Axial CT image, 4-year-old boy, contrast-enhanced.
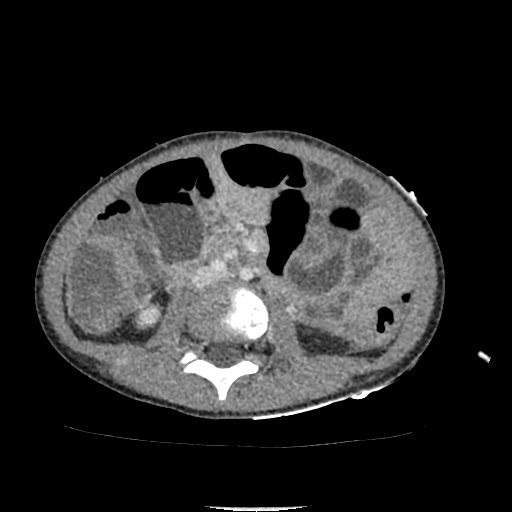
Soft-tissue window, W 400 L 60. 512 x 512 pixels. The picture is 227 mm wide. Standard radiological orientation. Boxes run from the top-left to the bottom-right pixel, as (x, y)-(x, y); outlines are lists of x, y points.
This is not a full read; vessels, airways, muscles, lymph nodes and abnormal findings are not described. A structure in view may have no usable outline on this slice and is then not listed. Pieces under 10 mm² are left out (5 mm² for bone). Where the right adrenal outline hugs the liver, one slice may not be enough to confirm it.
Outlined structures:
- Small intestine: outline (243, 142) (258, 142) (296, 153) (350, 174) (366, 184) (399, 219) (413, 240) (418, 256) (413, 285) (371, 306) (348, 336) (343, 337) (301, 321) (292, 302) (265, 288) (257, 267) (234, 261) (238, 252) (236, 247) (229, 247) (221, 257) (196, 267) (185, 284) (171, 284) (156, 230) (134, 191) (134, 180) (155, 164)
- Large intestine: outline (128, 185) (154, 230) (165, 265) (165, 277) (148, 298) (123, 315) (112, 330) (103, 335) (93, 335) (77, 325) (67, 309) (68, 258) (82, 228); outline (405, 291) (411, 291) (412, 296) (401, 324) (392, 338) (381, 347) (368, 350) (358, 350) (354, 348) (350, 343) (350, 336) (367, 312) (374, 306) (391, 300)
- Right kidney: (135, 305)-(160, 327)
- Bones: outline (189, 352) (194, 354) (196, 359) (206, 361) (217, 368) (228, 368) (245, 360) (254, 363) (258, 369) (254, 373) (244, 374) (236, 378) (228, 388) (225, 398) (221, 400) (219, 399) (217, 388) (211, 381) (194, 372) (184, 371) (184, 368) (187, 364) (183, 363) (181, 360); outline (239, 289) (243, 289) (254, 294) (261, 300) (266, 309) (267, 327) (265, 331) (258, 337) (250, 338) (243, 332) (239, 332) (232, 328) (224, 321) (228, 314) (233, 311) (232, 297) (235, 291)
- Skin surface: outline (281, 131) (312, 136) (351, 153) (398, 181) (421, 205) (441, 253) (444, 297) (436, 329) (416, 363) (400, 378) (368, 395) (265, 419) (211, 419) (153, 405) (114, 391) (70, 364) (44, 332) (35, 301) (40, 256) (50, 234) (67, 210) (102, 178) (171, 140) (201, 132) (255, 135)